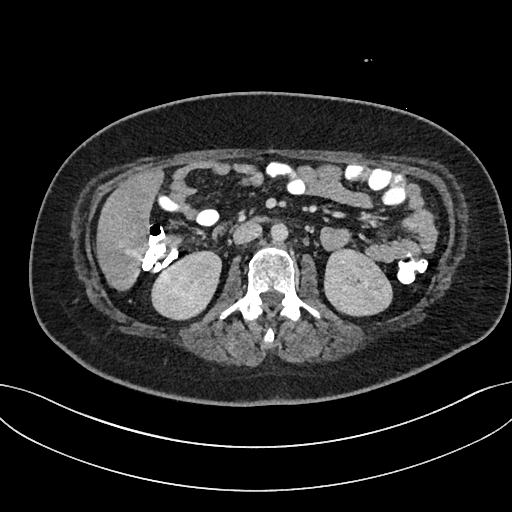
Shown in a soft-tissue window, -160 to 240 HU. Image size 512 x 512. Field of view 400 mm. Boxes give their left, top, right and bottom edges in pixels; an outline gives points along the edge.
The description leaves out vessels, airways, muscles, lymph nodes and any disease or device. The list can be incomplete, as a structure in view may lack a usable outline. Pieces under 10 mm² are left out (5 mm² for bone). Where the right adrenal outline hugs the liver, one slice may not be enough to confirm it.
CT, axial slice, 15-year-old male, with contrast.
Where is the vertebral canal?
At left=262, top=291, right=281, bottom=306.
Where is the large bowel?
At left=142, top=222, right=183, bottom=274; left=396, top=253, right=427, bottom=283; area 12.3 cm².
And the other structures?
- Liver: outline (153, 168) (161, 169) (163, 177) (149, 211) (147, 246) (135, 281) (128, 289) (119, 291) (110, 284) (98, 261) (96, 240) (100, 214) (107, 198) (117, 187) (127, 179); area 31.4 cm²
- Right kidney: outline (197, 252) (213, 253) (219, 258) (221, 264) (219, 277) (209, 301) (201, 311) (188, 319) (173, 319) (162, 315) (152, 303) (151, 290) (154, 282) (174, 263); area 21.0 cm²
- Small bowel: outline (204, 160) (253, 165) (263, 176) (260, 185) (251, 186) (241, 183) (242, 179) (247, 176) (245, 173) (232, 169) (226, 174) (218, 174) (208, 167) (195, 167) (190, 169) (183, 180) (187, 187) (194, 188) (196, 191) (185, 198) (185, 203) (197, 211) (207, 209) (215, 210) (219, 216) (210, 226) (201, 225) (194, 219) (188, 219) (182, 212) (167, 211) (157, 202) (159, 195) (167, 196) (169, 194) (173, 181) (172, 175) (175, 170) (185, 165); outline (271, 161) (285, 163) (295, 170) (301, 165) (316, 169) (320, 164) (332, 164) (344, 171) (347, 165) (358, 164) (403, 174) (407, 184) (419, 187) (419, 195) (424, 201) (422, 206) (433, 215) (437, 232) (433, 251) (414, 257) (411, 252) (406, 252) (386, 263) (366, 254) (365, 249) (371, 244) (412, 239) (415, 236) (413, 232) (403, 230) (400, 224) (404, 216) (414, 211) (408, 208) (409, 198) (391, 205) (382, 202) (382, 194) (390, 188) (389, 184) (372, 190) (365, 180) (347, 180) (342, 176) (339, 182) (348, 191) (366, 193) (372, 201) (371, 207) (352, 206) (318, 195) (289, 192) (286, 175) (273, 178) (265, 171); left=320, top=227, right=350, bottom=251; area 55.5 cm²
- Duodenum: left=251, top=215, right=279, bottom=222; area 1.0 cm²
- Left kidney: outline (343, 248) (363, 254) (385, 276) (392, 293) (389, 304) (384, 310) (366, 315) (352, 315) (336, 308) (326, 297) (324, 279) (328, 259) (333, 252); area 21.5 cm²
- Bone: outline (266, 248) (283, 250) (290, 257) (293, 262) (296, 295) (302, 302) (313, 308) (319, 316) (314, 315) (302, 305) (298, 307) (300, 314) (297, 319) (293, 320) (286, 315) (282, 315) (281, 311) (284, 308) (282, 300) (285, 295) (273, 287) (259, 294) (261, 312) (255, 318) (245, 318) (237, 307) (224, 317) (220, 317) (224, 311) (247, 293) (249, 263) (260, 250); left=265, top=329, right=273, bottom=341
- Body surface (skin): outline (226, 92) (293, 92) (372, 102) (425, 118) (465, 144) (489, 175) (510, 233) (510, 298) (493, 329) (475, 345) (416, 375) (359, 395) (306, 405) (220, 407) (166, 399) (99, 377) (58, 348) (36, 317) (28, 276) (36, 220) (54, 176) (84, 141) (125, 116) (176, 100)